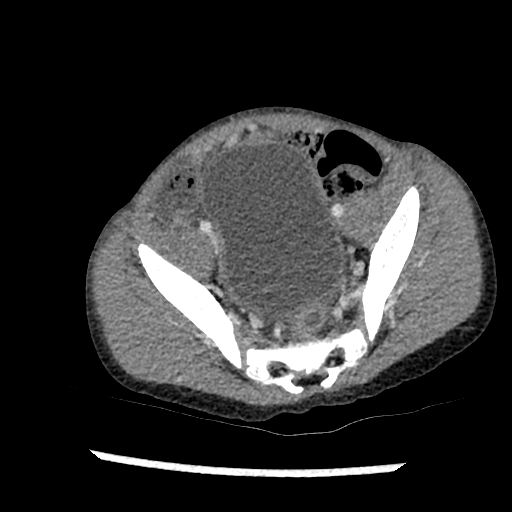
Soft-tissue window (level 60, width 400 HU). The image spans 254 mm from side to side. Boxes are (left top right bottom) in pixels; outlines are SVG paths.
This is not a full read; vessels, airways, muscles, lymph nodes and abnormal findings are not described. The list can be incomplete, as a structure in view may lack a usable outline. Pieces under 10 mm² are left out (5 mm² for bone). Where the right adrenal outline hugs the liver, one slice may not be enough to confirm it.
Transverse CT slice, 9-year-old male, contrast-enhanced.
Outlined structures:
- Small intestine: outline M188 153H202L204 155V162L198 180L199 208L191 215L181 219L161 217L155 214L149 206V195L152 187L158 176L172 161Z; outline M260 129H304L322 131L325 133L323 135L320 146L312 160L301 149L282 139H247L245 137L247 133L253 130Z
- Large intestine: (288 304 327 339); outline M339 128L347 129L369 141L381 155L384 167L382 176L357 195L329 203L315 168V159L327 132Z
- Urinary bladder: outline M260 139L285 142L307 157L339 234L346 261L344 281L328 299L269 320L250 314L230 295L224 280L220 238L200 195L204 168L218 152L233 144Z
- Skeleton: outline M142 243L204 286L224 313L230 316L234 339L240 353V367L234 365L213 340L167 300L154 285L138 253V247Z; outline M355 329H358L363 335L366 343L365 351L354 365L342 369L329 387H324L321 384L329 375L326 369L341 367L346 361L345 351L341 346L334 347L319 367L309 373H306L304 369H291L284 362L278 360H271L266 365L267 372L272 379L292 374L293 377L290 381L295 386L302 388L298 393H292L273 382L264 383L246 373L249 367L246 363V352L251 348L255 350L277 349L305 345L309 342L331 341Z; outline M411 187L417 190L419 196L416 234L400 274L383 305L381 320L371 340L368 336L362 303V292L368 278L371 253L401 199Z
- Outer skin contour: outline M266 106L312 110L358 130L419 145L446 162L469 187L485 220L494 255L496 295L491 317L480 335L462 351L427 373L351 403L247 422L167 403L120 384L105 368L94 346L87 320L85 285L90 255L104 226L171 150L214 120Z